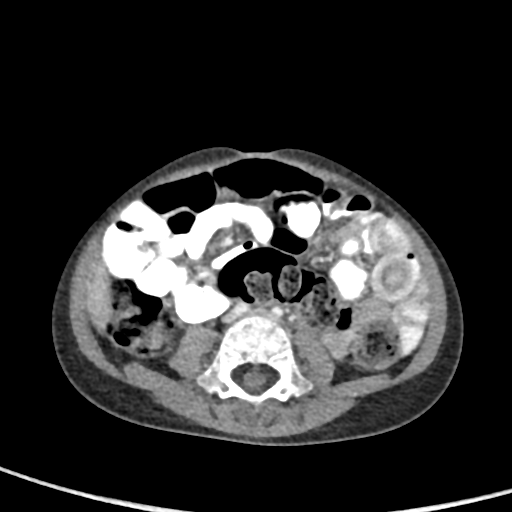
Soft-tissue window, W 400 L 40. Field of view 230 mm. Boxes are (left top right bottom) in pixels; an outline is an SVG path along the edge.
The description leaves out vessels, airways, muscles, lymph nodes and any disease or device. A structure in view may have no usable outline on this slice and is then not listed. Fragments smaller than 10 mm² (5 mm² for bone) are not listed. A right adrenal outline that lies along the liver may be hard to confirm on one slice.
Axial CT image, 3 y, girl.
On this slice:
Liver: (86 254 107 332); 2.4 cm²
Small intestine: outline M248 156L286 160L367 195L375 203L374 211L389 215L402 229L419 258L430 296L423 334L407 356L400 359L403 342L390 317L361 319L328 277L294 255L269 244L250 247L225 262L217 272L216 285L235 304L211 323L193 324L184 329L165 297L143 291L133 277L107 274L102 252L103 233L127 203L159 182Z; (320 331 350 360); 70.8 cm²
Large intestine: outline M110 278L133 279L140 291L162 298L170 305L178 325V343L170 354L159 358L135 357L105 337Z; outline M264 245L293 256L327 278L360 320H391L401 341V351L396 360L382 371L362 373L352 361L351 341L346 330L330 332L316 329L302 320L290 305L248 304L224 294L217 284L221 268L238 254Z; 27.6 cm²
Bones: outline M255 316L272 322L284 332L295 366L312 385L308 393L292 394L284 400L268 397L253 401L237 396L222 397L199 386L198 376L219 352L227 332L241 320Z with a hole M252 360L265 361L280 373L278 381L257 397L244 392L232 381L229 374L239 363Z
Skin surface: outline M210 145H228L242 150L292 146L319 154L351 169L381 189L424 228L453 276L463 322L461 351L453 376L440 397L426 411L395 429L356 439L310 445H253L132 423L96 406L75 388L60 365L52 337L53 299L68 256L88 226L122 192L172 160Z